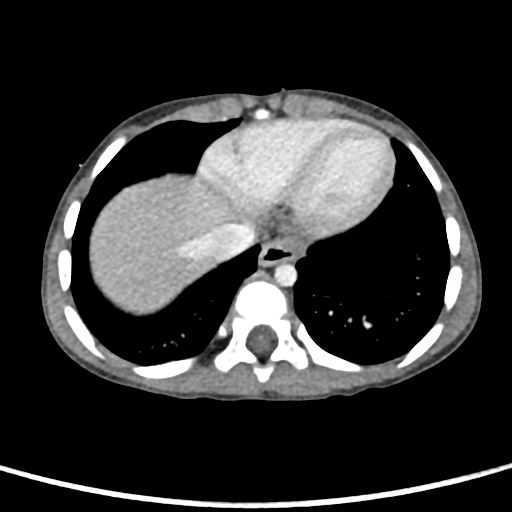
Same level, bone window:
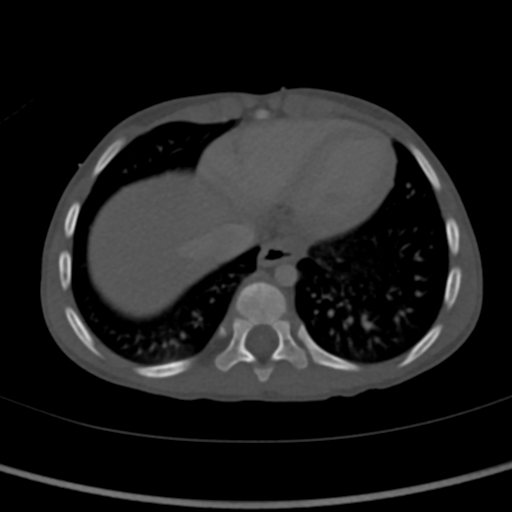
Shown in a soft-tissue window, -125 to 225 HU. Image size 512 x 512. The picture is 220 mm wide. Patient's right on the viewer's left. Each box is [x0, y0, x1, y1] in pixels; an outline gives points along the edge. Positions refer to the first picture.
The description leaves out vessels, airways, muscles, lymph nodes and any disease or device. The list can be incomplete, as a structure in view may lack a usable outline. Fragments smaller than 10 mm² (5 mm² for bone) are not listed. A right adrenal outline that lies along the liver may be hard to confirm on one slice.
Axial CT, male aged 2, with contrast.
Outlined structures:
| Label | Position |
|---|---|
| Vertebral canal | outline 258,326 268,327 275,337 275,344 272,350 264,355 257,354 252,351 248,342 251,332 |
| Right lung | outline 178,121 196,124 232,121 234,124 203,149 193,169 168,170 134,181 122,186 102,205 87,237 87,270 94,288 113,309 130,318 143,319 158,315 207,274 253,248 257,249 255,269 241,280 225,315 200,351 155,363 138,363 106,346 93,333 78,309 72,292 74,232 82,205 94,182 113,158 136,137 162,124 |
| Left lung | outline 396,142 415,159 431,186 443,220 448,260 443,298 430,327 408,349 382,361 355,361 326,350 309,333 296,310 296,284 300,278 297,265 308,257 312,249 328,247 350,235 380,207 394,186 398,163 394,148 with a hole 362,313 366,313 375,326 367,332 359,321 |
| Heart | outline 280,119 344,120 383,135 393,156 393,174 383,197 363,218 349,227 331,235 304,237 278,231 253,220 201,182 198,166 213,143 241,126 |
| Esophagus | outline 271,244 283,245 294,249 298,254 296,261 283,261 270,267 262,266 259,262 262,249 263,247 |
| Liver | outline 170,175 195,179 251,220 255,227 237,222 218,223 179,245 175,253 185,260 216,262 160,308 149,313 133,313 115,303 96,281 90,258 92,230 100,214 122,190 |
| Bone | [58, 250, 70, 289]; [64, 202, 79, 237]; outline 67,306 70,307 77,314 91,336 94,347 100,353 101,356 96,355 92,352 84,345 75,334 66,318 64,309; outline 120,138 122,138 124,141 122,145 102,169 94,176 92,176 94,167 101,155 113,142; outline 181,360 191,361 189,366 184,371 173,376 163,378 149,378 140,375 134,369 139,367 166,364 169,362; outline 261,281 275,286 283,295 286,310 280,319 289,322 289,333 304,351 307,364 303,368 298,368 287,359 273,360 271,355 278,346 278,336 269,324 259,323 247,333 244,344 254,356 255,361 239,361 223,371 216,366 215,360 227,348 233,337 234,319 242,317 236,309 238,296 248,284; [254, 367, 272, 381]; outline 301,324 303,325 305,331 313,342 322,350 342,360 356,365 359,369 356,371 339,370 316,363 313,360 304,342 298,336 298,329; outline 438,324 440,324 442,328 434,342 423,353 411,362 399,366 410,351; outline 410,144 422,153 434,170 441,185 439,190 437,190 434,187 428,178 410,148; [445, 267, 461, 308]; [446, 217, 460, 252] |
| Body surface (skin) | outline 296,88 345,94 388,111 411,130 441,167 461,202 480,261 481,302 475,323 466,338 438,363 397,383 348,395 301,401 172,397 110,381 79,365 60,347 48,327 42,306 41,280 44,247 54,214 70,182 86,160 123,122 155,106 208,94 266,93 |